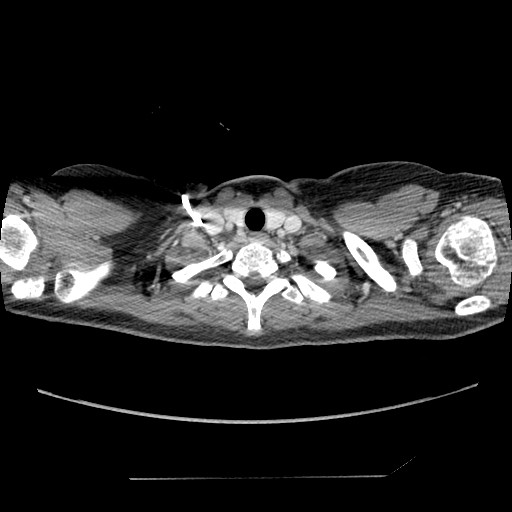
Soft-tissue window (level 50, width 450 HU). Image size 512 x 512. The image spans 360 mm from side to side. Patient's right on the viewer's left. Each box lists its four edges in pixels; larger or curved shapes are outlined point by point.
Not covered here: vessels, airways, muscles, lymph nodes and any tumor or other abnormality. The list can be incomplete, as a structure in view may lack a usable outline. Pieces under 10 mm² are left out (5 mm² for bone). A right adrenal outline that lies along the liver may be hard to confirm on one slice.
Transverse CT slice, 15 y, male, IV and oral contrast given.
On this slice:
Spinal canal: outline (251, 273) (258, 273) (262, 277) (264, 284) (260, 290) (253, 291) (247, 288) (244, 281) (244, 277)
Esophagus: left=245, top=232, right=269, bottom=241
Skeleton: outline (10, 214) (20, 216) (20, 219) (28, 225) (36, 238) (36, 244) (29, 253) (28, 260) (21, 269) (14, 269) (1, 258) (0, 246) (2, 239) (2, 221); outline (40, 278) (43, 279) (43, 288) (40, 295) (36, 297) (18, 298) (11, 290) (14, 283) (18, 280) (22, 280) (25, 283) (28, 279) (38, 280); outline (101, 266) (105, 266) (107, 268) (106, 272) (100, 276) (95, 281) (95, 283) (76, 300) (67, 302) (59, 299) (55, 295) (54, 291) (56, 275) (58, 273) (61, 275) (70, 269) (76, 270) (79, 268) (84, 268) (89, 271) (92, 271); outline (224, 250) (231, 251) (232, 255) (230, 259) (217, 265) (200, 270) (192, 275) (184, 283) (176, 281) (172, 276) (175, 272) (183, 269) (187, 265) (191, 263) (200, 262); outline (256, 241) (261, 242) (261, 245) (271, 252) (271, 258) (277, 266) (276, 270) (270, 274) (271, 276) (286, 279) (298, 291) (299, 286) (293, 277) (304, 276) (327, 293) (327, 301) (318, 303) (308, 296) (304, 296) (302, 303) (299, 304) (286, 301) (282, 295) (288, 288) (285, 285) (271, 295) (262, 306) (259, 329) (250, 330) (248, 329) (247, 306) (236, 292) (231, 290) (229, 295) (227, 294) (220, 300) (212, 299) (210, 290) (205, 297) (194, 295) (202, 282) (210, 284) (212, 289) (216, 284) (225, 289) (227, 286) (223, 282) (225, 277) (223, 274) (234, 276) (236, 272) (232, 269) (232, 264) (238, 252) (243, 246) with a hole (251, 271) (255, 271) (268, 282) (256, 294) (246, 289) (246, 276); left=277, top=250, right=295, bottom=267; outline (317, 261) (323, 261) (333, 268) (335, 271) (335, 275) (332, 280) (323, 281) (324, 277) (315, 268); outline (346, 232) (354, 234) (371, 248) (379, 264) (392, 277) (395, 283) (395, 287) (393, 290) (387, 291) (384, 289) (356, 261) (346, 245) (344, 235); outline (407, 239) (411, 239) (415, 243) (419, 263) (421, 266) (420, 272) (414, 275) (410, 273) (409, 268) (402, 257) (402, 250); outline (467, 216) (477, 218) (487, 225) (494, 242) (496, 260) (491, 272) (484, 279) (465, 286) (452, 279) (448, 267) (435, 257) (435, 250) (445, 231); outline (474, 296) (483, 296) (489, 301) (489, 305) (480, 311) (462, 315) (458, 314) (456, 312) (457, 305) (460, 302)
Outer skin contour: outline (388, 161) (414, 162) (442, 172) (482, 174) (499, 183) (510, 215) (511, 282) (505, 310) (494, 325) (452, 339) (389, 339) (251, 349) (177, 343) (38, 319) (13, 312) (2, 298) (1, 215) (12, 181) (20, 173) (44, 176) (68, 166) (100, 164) (172, 185) (212, 186) (250, 175) (285, 180) (320, 178) (352, 166)